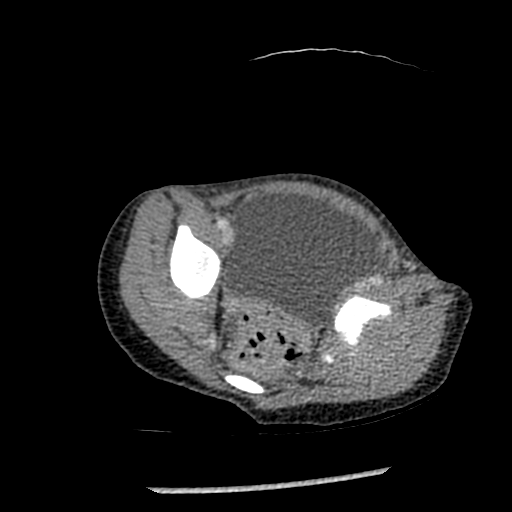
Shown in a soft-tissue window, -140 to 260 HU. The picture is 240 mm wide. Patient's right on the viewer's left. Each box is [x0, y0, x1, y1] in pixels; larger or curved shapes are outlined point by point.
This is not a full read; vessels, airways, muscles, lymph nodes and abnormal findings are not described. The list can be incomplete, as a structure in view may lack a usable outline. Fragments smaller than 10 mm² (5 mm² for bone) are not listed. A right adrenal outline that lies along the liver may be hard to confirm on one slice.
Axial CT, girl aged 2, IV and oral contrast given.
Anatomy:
[{"structure": "rectum", "location": ["outline 227,302 272,310 314,329 317,342 306,368 282,382 256,379 232,368 226,360 222,344 224,304"], "area": "12.8 cm²"},
{"structure": "urinary bladder", "location": ["outline 274,193 304,196 338,208 367,225 377,240 380,252 377,266 365,276 343,285 337,291 325,320 320,323 312,324 275,305 236,299 225,292 226,267 238,239 234,212 257,196"], "area": "31.4 cm²"},
{"structure": "bones", "location": ["outline 181,225 186,225 192,235 209,247 219,260 218,274 212,287 206,294 199,297 186,295 175,285 171,277 170,258 178,228", "[225, 375, 263, 393]", "outline 354,296 385,304 389,307 389,313 385,315 379,314 369,318 366,322 363,322 361,324 362,327 356,337 356,340 352,344 349,344 346,339 345,332 343,330 337,330 335,328 334,322 336,318 335,317 343,305"]},
{"structure": "skin surface", "location": ["outline 276,173 324,176 357,190 382,211 411,249 434,272 468,295 471,309 461,342 446,378 431,394 407,407 345,423 267,425 225,401 149,374 116,342 100,306 97,270 106,236 126,205 140,194 163,186"]}]